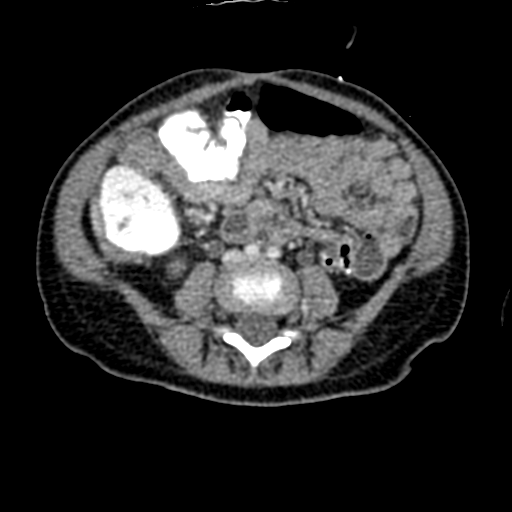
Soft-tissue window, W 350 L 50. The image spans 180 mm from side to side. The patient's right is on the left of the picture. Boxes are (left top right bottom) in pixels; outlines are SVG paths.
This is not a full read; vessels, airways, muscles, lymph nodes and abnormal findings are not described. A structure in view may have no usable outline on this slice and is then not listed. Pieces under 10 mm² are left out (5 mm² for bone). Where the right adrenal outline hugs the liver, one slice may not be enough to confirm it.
Pediatric CT, axial slice, boy, younger than 2 years, with intravenous and oral contrast.
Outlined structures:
- Liver: outline M106 157L108 158L99 175L97 186L99 228L101 234L110 245L130 257L131 259L128 262H113L108 260L96 237L92 225L89 201L90 188L99 167Z
- Large bowel: outline M111 164L129 166L157 180L174 198L180 233L176 244L167 252L151 257L135 255L116 247L105 238L99 217V181L105 167Z; outline M262 79L360 116L367 124L366 133L361 137H314L290 131L276 132L260 122L253 105L247 127V145L239 159L236 178L230 182L186 179L183 167L158 136L162 118L180 108H195L215 129L222 115L225 96L245 88L254 101Z; (319 233 353 275)
- Small bowel: outline M253 118L275 134L322 140L335 137L387 138L411 164L410 178L418 187L417 229L412 240L394 256L377 279L365 282L354 276L355 229L346 218L320 213L314 206L309 187L298 177L288 174L265 176L256 187L255 195L284 202L291 215L303 226L340 232L328 243L304 236L280 246L257 241L229 243L218 233L223 217L218 205L187 201L158 175H148L116 160L115 152L121 140L133 130L146 128L154 133L182 168L185 181L231 184L238 178L240 160L249 145V127Z
- Right kidney: (163 253 190 280)
- Bone: outline M225 331L236 333L253 347H260L274 338L283 337L285 332L288 331L294 332L295 335L288 337L290 339V342L287 346L273 351L259 361L256 365H252L238 348L224 340L223 335Z; (234 276 280 301)
- Body surface (skin): outline M205 67L265 73L314 71L358 85L397 111L426 141L449 172L463 202L468 224L469 281L465 304L450 334L425 352L395 385L375 393L298 405L256 407L224 404L113 375L67 347L52 329L38 291L35 246L42 207L59 168L84 138L129 100L167 78Z